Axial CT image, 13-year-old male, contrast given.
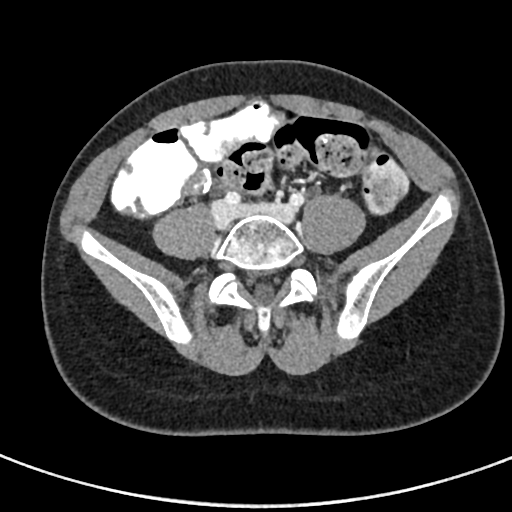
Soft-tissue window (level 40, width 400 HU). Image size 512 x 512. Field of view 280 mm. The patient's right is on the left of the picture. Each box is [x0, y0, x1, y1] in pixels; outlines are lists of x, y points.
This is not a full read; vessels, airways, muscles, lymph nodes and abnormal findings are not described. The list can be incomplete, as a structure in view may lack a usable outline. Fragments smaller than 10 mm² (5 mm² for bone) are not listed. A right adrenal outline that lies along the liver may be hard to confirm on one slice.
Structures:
Large bowel: outline 170,127 180,128 179,135 198,164 195,175 187,184 185,200 151,219 136,220 119,214 108,199 118,167 147,136; outline 302,114 364,124 374,144 390,155 409,179 410,187 397,207 383,215 374,215 362,197 361,174 333,177 303,160 289,171 275,165 273,187 257,196 233,189 213,175 214,166 244,141 251,139 268,144 279,124
Small bowel: outline 257,96 286,111 287,116 274,127 268,142 248,137 215,162 210,171 213,178 223,187 225,191 222,195 210,196 208,192 200,196 189,196 188,186 198,174 200,163 181,135 182,125 227,116
Bone: outline 84,232 89,233 121,262 142,274 154,278 167,289 191,336 187,342 177,342 166,334 149,300 127,276 83,249 82,238; outline 224,273 231,273 234,276 234,278 226,282 223,286 225,287 228,284 235,282 237,285 237,293 251,307 246,308 233,304 217,303 214,301 213,302 210,299 209,291 212,282 218,276; outline 249,215 267,215 275,218 294,235 303,249 283,265 263,269 241,267 228,259 216,257 233,227; [259, 308, 269, 330]; outline 296,269 303,269 311,274 315,283 316,292 311,295 312,299 310,301 301,300 282,306 280,305 281,302 291,290 291,274; outline 440,195 449,202 451,216 425,233 391,267 374,294 366,322 360,331 354,337 343,338 338,333 337,328 347,303 348,285 354,276 364,267 389,256 400,248 415,233
Body surface (skin): outline 234,60 303,60 356,76 390,96 420,120 463,167 473,185 495,247 505,295 505,326 491,372 479,389 452,411 420,425 372,435 271,433 174,437 133,429 103,417 80,401 60,376 44,334 40,270 50,208 66,171 84,145 119,110 149,88 198,66